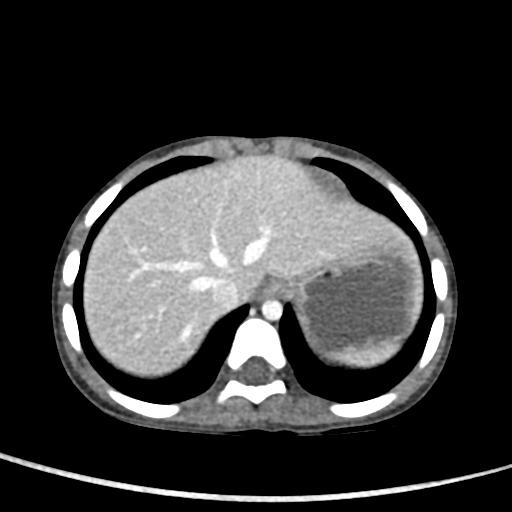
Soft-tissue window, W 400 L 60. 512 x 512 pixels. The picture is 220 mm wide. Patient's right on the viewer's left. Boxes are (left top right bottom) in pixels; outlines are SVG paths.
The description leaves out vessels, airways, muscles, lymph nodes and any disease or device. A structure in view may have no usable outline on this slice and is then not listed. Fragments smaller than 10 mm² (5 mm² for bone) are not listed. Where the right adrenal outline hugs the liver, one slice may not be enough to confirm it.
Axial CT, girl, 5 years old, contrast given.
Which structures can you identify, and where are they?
Vertebral canal: (241 356 272 385)
Right lung: outline M82 271L81 313L93 349L110 368L127 378L141 382L165 380L187 368L204 347L214 327L229 314L243 306L246 307L245 316L237 324L229 348L211 384L200 393L185 399L157 403L133 397L103 377L84 350L74 307V288Z; outline M182 156H192L195 158L204 159L206 161L198 165L185 167L178 171L168 173L162 177H158L150 183H146L130 193L116 207L113 208V210L99 226L97 232L92 237L88 245V249L84 257V265L82 267L81 261L91 231L98 219L109 208L116 197L131 182H133L147 170Z
Left lung: outline M319 158L334 160L362 172L393 197L418 234L435 295L429 332L413 366L386 391L360 401L323 397L309 391L298 380L280 335V321L285 308H290L307 349L319 363L345 374L371 373L389 364L404 350L420 323L426 301L424 266L412 236L391 217L357 199L339 175L316 163Z
Esophagus: (256 277 291 299)
Liver: outline M260 155L282 156L297 162L326 197L353 201L383 215L407 237L409 244L399 241L379 243L288 278L265 274L245 301L210 326L196 351L177 370L160 377L146 378L114 367L95 347L83 307L86 265L102 226L123 202L164 178L193 168Z
Spleen: outline M400 339L402 342L398 350L387 359L375 365H352L330 359L325 355L364 350L389 344Z
Stomach: outline M387 244L402 245L413 261L417 302L410 328L400 338L386 343L346 351L319 352L308 340L302 326L293 280Z
Bone: (62 304 79 350); (63 250 79 285); outline M119 183H121V187L114 198L92 223L87 226L85 224V217L90 208L101 195L111 187Z; outline M110 390L124 396L151 404L174 405L177 406L178 410L168 417L156 418L146 416L131 410L117 402L110 395Z; outline M231 380H234L246 386L266 385L276 380H280L284 385L285 391L283 393L270 394L257 403L240 395H231L223 401H219L218 399L220 394Z; (228 318 285 369); outline M391 393L395 394V397L388 404L374 412L362 416H340L334 413L331 409L332 406L337 404H353L364 402Z; outline M388 183H391L407 195L419 209L426 224L427 230L425 235H423L420 232L402 208L389 188Z; outline M439 314L443 315L444 320L440 340L432 357L423 367H420V362L426 347V343L430 334L432 324Z; (432 259 447 300)
Body surface (skin): outline M207 136H294L347 150L380 168L425 211L451 260L456 312L449 350L441 370L413 405L383 421L316 435L257 431L208 434L160 429L117 419L96 407L76 386L60 357L52 314L56 264L72 225L100 190L142 158Z